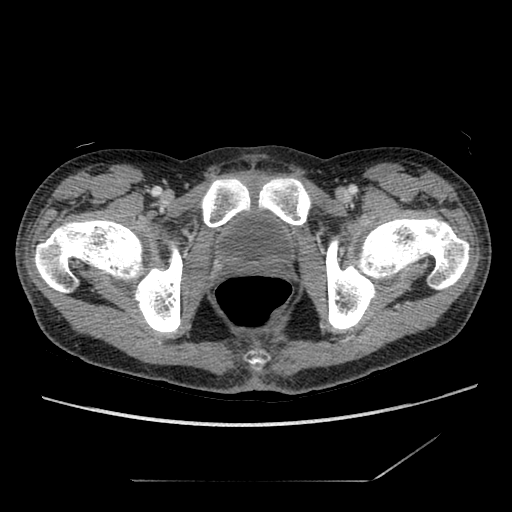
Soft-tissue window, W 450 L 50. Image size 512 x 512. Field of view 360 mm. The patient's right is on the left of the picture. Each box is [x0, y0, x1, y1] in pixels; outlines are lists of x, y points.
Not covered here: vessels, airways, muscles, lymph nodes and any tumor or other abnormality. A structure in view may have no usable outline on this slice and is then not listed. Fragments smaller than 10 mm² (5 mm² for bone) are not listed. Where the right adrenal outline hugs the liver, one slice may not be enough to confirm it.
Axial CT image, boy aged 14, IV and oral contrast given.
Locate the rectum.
Outline 233,274 276,275 289,278 293,282 291,299 274,323 261,331 244,332 234,329 226,321 214,301 212,290 221,279.
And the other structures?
- Upper right femur: outline 93,221 114,222 129,229 141,244 143,266 133,276 119,278 71,255 67,258 67,267 78,280 77,287 68,292 53,288 44,280 37,267 36,245 44,243 62,224
- Bladder: outline 251,209 271,212 285,225 293,243 294,258 291,261 276,265 242,267 227,265 217,259 215,245 221,230 231,219
- Upper left femur: outline 427,218 439,218 457,237 468,243 467,263 448,287 439,290 427,283 427,277 436,266 431,254 387,277 375,278 360,270 360,257 366,238 375,228 394,220
- Remaining bones: [116, 278, 129, 284]; [135, 267, 146, 277]; outline 174,248 177,250 182,262 179,296 180,324 172,332 160,332 152,328 145,320 139,307 139,302 136,299 136,291 139,283 153,268 163,271 170,266; [202, 179, 249, 227]; [251, 359, 260, 363]; [259, 179, 310, 225]; outline 334,241 337,242 336,258 339,268 343,271 347,267 352,266 371,282 374,290 374,294 358,322 345,329 335,328 328,319 326,255 328,248
- Body surface (skin): outline 231,146 284,146 322,158 355,150 396,146 420,150 447,165 475,193 491,242 487,278 461,330 436,350 401,365 378,371 359,381 300,395 271,392 224,395 187,389 92,365 52,343 34,316 16,267 18,229 30,199 43,181 68,160 93,150 125,148 157,152 173,158 190,158